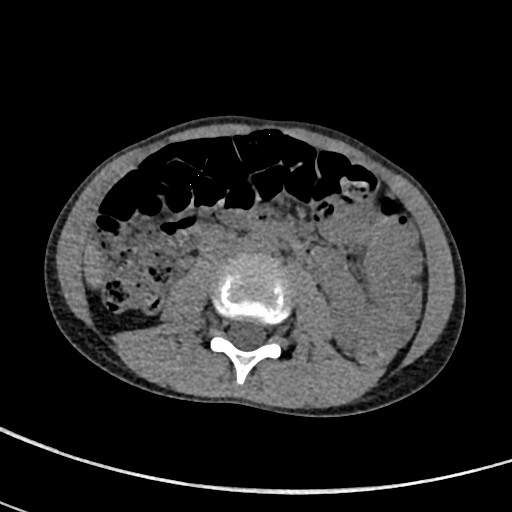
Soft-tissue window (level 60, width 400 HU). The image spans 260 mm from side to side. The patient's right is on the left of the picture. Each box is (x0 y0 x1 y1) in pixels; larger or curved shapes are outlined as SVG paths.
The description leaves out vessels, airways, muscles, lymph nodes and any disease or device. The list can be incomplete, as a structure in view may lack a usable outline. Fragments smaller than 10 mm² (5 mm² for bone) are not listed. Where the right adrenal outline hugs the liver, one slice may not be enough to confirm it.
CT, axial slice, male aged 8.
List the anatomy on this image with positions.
[{"structure": "liver", "location": ["(84 240 103 291)"]},
{"structure": "small bowel", "location": ["outline M266 127L281 129L359 160L379 175V191L376 192L367 181L353 179L343 187L346 198L353 205L376 210L386 218L405 211L417 227L422 241L423 269L419 279L423 289L422 311L403 348L371 339L361 342L351 356L342 352L334 340L332 307L327 294L307 267L292 255L246 250L201 258L177 278L173 260L165 254L153 253L139 261L134 278L117 273L104 276V261L93 238L92 217L100 197L117 177L162 144Z"]},
{"structure": "large bowel", "location": ["outline M154 255L168 258L173 265V280L165 290L164 302L159 313L149 317L136 308L126 309L118 314L109 312L101 301V289L105 280L111 276H121L135 280L140 263Z", "outline M356 181L368 184L379 200L383 196L391 197L397 206V211L392 215L387 216L381 214L376 208L364 207L352 202L346 194V187L351 182Z", "(354 341 395 368)"]},
{"structure": "bone", "location": ["outline M214 338H222L228 341L237 349L245 352H250L269 344H276L279 347V354L276 357H265L258 361L249 370L243 381L239 382L235 366L230 357L224 352L215 351L211 347V342Z", "outline M228 278H231L228 289V299L235 304L245 301L257 302L267 308L274 309L278 304V295L275 289L276 287H279L283 301L281 308L286 313V315L281 320L270 323L258 316L243 314L227 315L221 312L216 307L214 300L220 294L221 288Z"]},
{"structure": "body surface (skin)", "location": ["outline M214 116H244L271 123L303 122L336 130L394 162L426 190L451 231L465 281V311L459 337L443 368L426 385L394 403L364 413L334 417L290 415L231 403L182 400L146 391L98 367L67 340L50 310L44 280L46 247L62 208L83 180L115 153L181 124Z"]}]